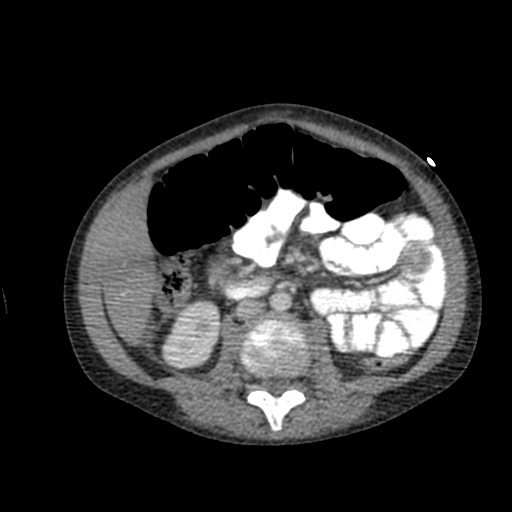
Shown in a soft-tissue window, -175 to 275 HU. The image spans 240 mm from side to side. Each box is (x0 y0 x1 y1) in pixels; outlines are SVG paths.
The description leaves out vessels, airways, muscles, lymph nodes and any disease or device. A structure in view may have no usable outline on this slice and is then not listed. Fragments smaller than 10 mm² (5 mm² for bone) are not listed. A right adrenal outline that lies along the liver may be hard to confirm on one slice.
Transverse CT slice, male, 5 years old, with intravenous and oral contrast.
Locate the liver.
Outline M145 176L151 180V185L143 224L157 267V281L145 334L141 341L132 344L118 334L108 313L102 284V252L118 203Z.
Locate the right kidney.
Outline M200 300L213 302L219 312V334L215 346L209 358L200 365L185 368L171 367L165 362L162 353V347L168 332L180 312L188 304Z.
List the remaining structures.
Duodenum: outline M216 254H221L226 257L243 272H272L274 275V284L271 291L263 297L231 300L217 293L206 279V266L208 261Z
Small intestine: outline M278 191L299 194L319 204L329 217L341 222L370 212L384 218L412 213L425 216L431 222L443 258L444 299L437 324L421 346L384 355L346 353L332 345L330 327L312 307L309 296L314 288L345 287L346 282L333 275L322 263L316 233L295 232L285 243L276 265L260 271L245 270L232 257L220 252V242L240 229Z
Large intestine: outline M264 122L297 126L387 160L401 172L425 204V211L382 213L369 209L351 219H338L319 201L304 197L295 189L280 187L269 194L244 223L203 251L193 268L187 300L171 319L164 321L157 313L159 266L147 228L148 201L156 180L170 166Z; outline M404 352H408L410 355L407 361L400 367L391 371H367L361 366L362 361L368 356H391Z
Bones: outline M267 321H275L283 326H286V328L289 330V335L296 332L298 334H301V340L295 339V343H292L285 339L276 337L271 341V346L269 349L272 352H275V356L267 355L260 348L252 343L245 344L247 341H251L249 336L250 333H258L260 331L257 329V327Z; outline M257 390L265 391L275 399L279 398L288 390H297L303 394L304 400L291 407L282 417L280 428L274 430L264 411L259 406L248 401L247 397L249 394Z
Skin surface: outline M266 104L312 106L346 116L390 136L427 161L463 215L475 247L481 279L482 305L477 342L467 366L452 384L405 413L374 427L332 439L293 445H244L210 439L181 429L110 395L95 385L80 366L69 340L64 316L63 285L70 245L86 211L108 182L147 151L187 130L236 110Z